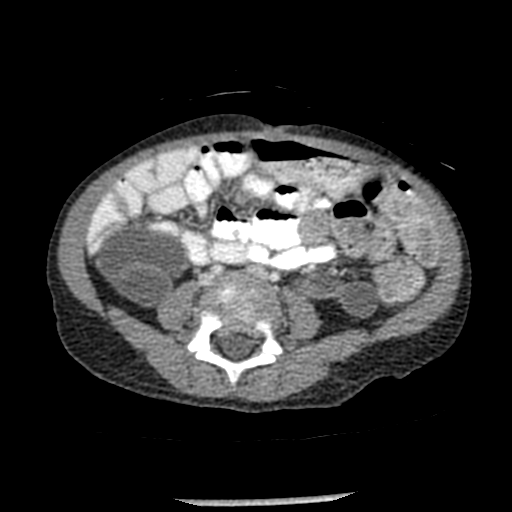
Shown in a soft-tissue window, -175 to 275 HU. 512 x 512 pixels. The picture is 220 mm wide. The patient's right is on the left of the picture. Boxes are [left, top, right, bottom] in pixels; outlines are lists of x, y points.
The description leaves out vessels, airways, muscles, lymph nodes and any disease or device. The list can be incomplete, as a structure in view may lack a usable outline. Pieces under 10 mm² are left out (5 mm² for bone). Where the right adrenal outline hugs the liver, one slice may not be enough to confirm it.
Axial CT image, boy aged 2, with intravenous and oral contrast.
On this slice:
[{"structure": "small bowel", "location": ["outline 223,138 244,141 253,155 253,166 272,179 315,189 333,201 354,195 364,182 378,176 392,174 406,179 435,218 442,244 440,261 427,266 402,254 372,264 347,255 288,271 259,264 213,263 199,266 191,262 178,237 131,223 114,229 88,257 85,236 91,215 104,193 125,170 170,148"]},
{"structure": "large bowel", "location": ["outline 258,137 297,140 377,164 384,170 381,174 366,179 351,195 330,199 315,187 276,179 258,169 255,166 255,156 248,146 250,139", "[300, 209, 334, 241]", "[371, 256, 425, 308]"]},
{"structure": "bone", "location": ["outline 203,312 217,316 221,322 221,325 209,334 210,351 221,358 238,364 258,356 262,352 262,346 267,339 266,334 257,328 257,323 261,321 269,325 271,336 280,347 281,352 275,354 275,360 270,363 244,368 235,381 232,382 223,367 209,361 198,359 195,356 196,353 188,349 189,343 200,328 202,316 205,315", "[216, 285, 236, 307]"]},
{"structure": "body surface (skin)", "location": ["outline 230,113 276,126 323,125 358,134 401,157 441,190 462,227 471,270 470,298 464,323 457,338 443,354 408,374 373,383 339,405 242,412 173,403 134,393 92,374 69,353 56,326 47,280 47,255 56,220 70,194 95,169 140,140 188,120"]}]